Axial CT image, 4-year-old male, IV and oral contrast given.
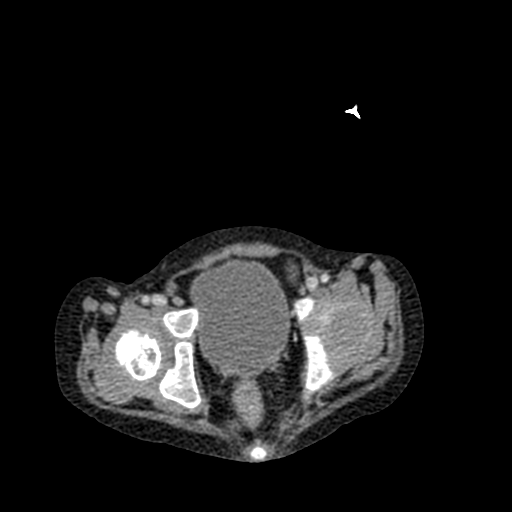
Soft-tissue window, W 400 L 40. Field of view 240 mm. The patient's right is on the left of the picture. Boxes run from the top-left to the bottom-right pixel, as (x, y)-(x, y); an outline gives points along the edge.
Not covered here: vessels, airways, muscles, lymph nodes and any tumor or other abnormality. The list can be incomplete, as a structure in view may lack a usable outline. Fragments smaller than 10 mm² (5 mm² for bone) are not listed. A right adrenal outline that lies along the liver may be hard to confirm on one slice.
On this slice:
- Right femoral head: (115, 328)-(160, 379); 3.6 cm²
- Urinary bladder: outline (230, 261) (254, 261) (268, 270) (283, 294) (287, 309) (288, 330) (283, 347) (266, 367) (252, 374) (228, 375) (222, 372) (199, 343) (200, 312) (191, 294) (192, 285) (199, 276); 19.2 cm²
- Rectum: (231, 378)-(264, 430); 3.0 cm²
- Large intestine: (284, 257)-(300, 286)
- Other bones: outline (179, 342) (188, 342) (191, 345) (193, 378) (200, 398) (198, 404) (192, 408) (187, 407) (175, 400) (164, 397) (159, 387) (167, 371) (174, 368) (176, 365) (175, 347); (163, 309)-(197, 337); (251, 447)-(265, 457); (296, 299)-(312, 319); (304, 332)-(331, 390)
- Skin surface: outline (237, 226) (273, 227) (331, 248) (385, 254) (405, 267) (421, 304) (423, 344) (415, 370) (400, 394) (384, 408) (344, 425) (315, 443) (266, 461) (224, 459) (131, 437) (96, 421) (72, 404) (58, 382) (54, 352) (56, 319) (68, 293) (89, 278) (135, 278) (185, 242) (208, 232)